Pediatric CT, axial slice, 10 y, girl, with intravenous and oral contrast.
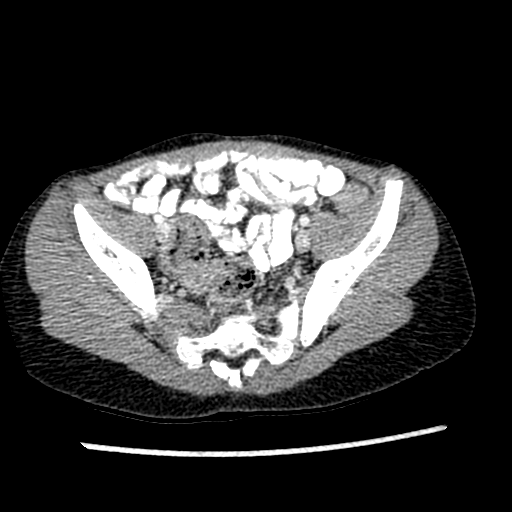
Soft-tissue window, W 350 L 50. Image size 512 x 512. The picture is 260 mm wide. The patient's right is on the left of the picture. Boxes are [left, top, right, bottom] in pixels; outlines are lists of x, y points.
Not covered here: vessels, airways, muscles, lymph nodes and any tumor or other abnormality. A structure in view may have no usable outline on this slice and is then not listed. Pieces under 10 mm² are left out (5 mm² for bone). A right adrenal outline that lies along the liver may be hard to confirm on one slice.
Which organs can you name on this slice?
Small intestine and large intestine.
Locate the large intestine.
Outline 177,214 194,216 219,249 226,254 243,256 259,271 263,279 261,285 232,311 218,314 209,308 201,296 178,291 166,283 157,255 168,241 170,219; [332, 180, 369, 213].
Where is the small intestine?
Outline 226,148 310,158 330,164 344,174 342,185 328,195 318,192 312,206 295,204 292,207 294,214 290,233 293,253 269,271 261,271 245,252 222,249 202,220 193,213 178,212 170,216 142,213 113,205 104,198 103,191 108,182 144,162 153,159 193,161.
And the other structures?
Skeleton: outline 78,204 109,236 143,261 153,287 155,305 152,311 145,315 142,314 92,259 80,238 74,216 74,208; outline 389,180 401,183 391,237 359,274 310,343 305,344 296,336 291,353 280,363 271,362 256,347 250,347 235,357 228,357 217,347 205,348 197,367 190,367 180,358 177,352 180,338 207,336 226,321 243,316 249,319 257,332 277,337 282,332 282,312 294,303 299,307 304,304 320,267 329,260 350,253 367,235 380,210; outline 212,362 220,362 230,369 238,371 240,373 239,384 233,385 226,377 221,377 217,375 212,369; [243, 360, 257, 375]
Outer skin contour: outline 189,133 295,136 384,160 413,175 447,218 469,273 476,312 473,330 465,345 445,361 393,387 339,405 305,411 156,419 93,405 38,381 24,363 1,299 1,250 21,216 33,200 62,174 108,162 167,138